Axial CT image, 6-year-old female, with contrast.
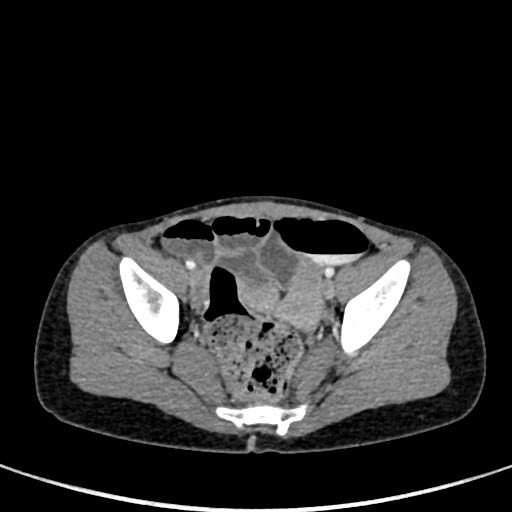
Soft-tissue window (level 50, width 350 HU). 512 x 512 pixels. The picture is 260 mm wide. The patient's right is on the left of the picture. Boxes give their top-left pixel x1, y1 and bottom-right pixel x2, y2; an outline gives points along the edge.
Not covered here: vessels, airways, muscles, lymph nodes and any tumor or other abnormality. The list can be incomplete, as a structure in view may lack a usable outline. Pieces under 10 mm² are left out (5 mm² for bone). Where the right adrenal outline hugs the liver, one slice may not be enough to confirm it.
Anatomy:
Small intestine: outline [232, 214, 336, 217, 365, 233, 370, 247, 360, 258, 347, 264, 328, 265, 321, 272, 324, 310, 313, 331, 306, 333, 277, 317, 253, 309, 241, 296, 238, 274, 231, 267, 218, 261, 203, 266, 193, 257, 180, 257, 168, 252, 162, 245, 163, 231, 178, 220, 208, 220]. The rectum is at outline [214, 264, 234, 272, 239, 296, 252, 312, 286, 324, 299, 336, 303, 352, 291, 373, 289, 393, 283, 399, 274, 402, 239, 401, 224, 385, 216, 359, 206, 342, 201, 317, 208, 301, 208, 276]. The skeleton is at outline [125, 258, 135, 262, 175, 296, 177, 300, 177, 330, 170, 341, 160, 341, 148, 333, 130, 308, 120, 276, 120, 264]; outline [257, 406, 270, 406, 278, 408, 280, 410, 303, 407, 304, 414, 300, 419, 292, 421, 286, 431, 281, 434, 278, 432, 277, 426, 274, 423, 257, 422, 237, 425, 231, 420, 220, 416, 217, 412, 220, 408, 226, 408, 230, 410, 243, 410]; outline [402, 260, 408, 264, 409, 271, 397, 304, 379, 329, 363, 345, 351, 352, 346, 351, 342, 345, 342, 323, 346, 305]. The outer skin contour is at outline [253, 195, 307, 200, 352, 216, 417, 232, 437, 244, 455, 262, 475, 302, 486, 356, 481, 394, 465, 416, 418, 435, 363, 447, 290, 456, 231, 456, 108, 437, 64, 423, 43, 407, 34, 383, 35, 339, 46, 298, 67, 258, 88, 238, 112, 226, 178, 212, 213, 200].